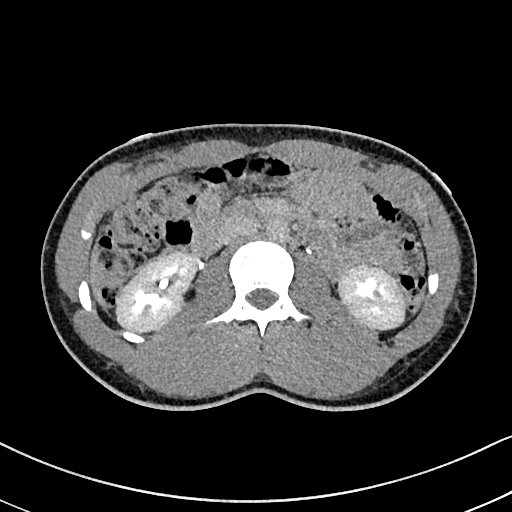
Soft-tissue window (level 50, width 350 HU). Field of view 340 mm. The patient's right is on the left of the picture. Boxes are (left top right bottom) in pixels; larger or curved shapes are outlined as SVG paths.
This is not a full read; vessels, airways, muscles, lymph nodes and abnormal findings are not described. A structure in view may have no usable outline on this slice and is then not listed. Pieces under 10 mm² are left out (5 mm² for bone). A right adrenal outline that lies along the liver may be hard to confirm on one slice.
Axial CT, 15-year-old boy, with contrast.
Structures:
- Liver: outline M95 244L97 245L95 260V274L97 286L101 299L107 309H104L99 303L93 293L90 284V264Z
- Large intestine: outline M102 235L108 236L118 247L142 253L147 258L145 264L131 275L120 287L112 307L106 304L101 294L98 279V239Z; (398 273 426 313)
- Small intestine: outline M256 155L275 156L305 168L343 174L389 198L401 210L406 224L419 239L424 273L399 271L394 276L381 267L359 264L346 269L334 283L330 282L301 229L288 215L294 202L292 198L276 190L251 191L227 197L218 215L221 246L205 258L192 251L177 249L149 260L146 253L120 245L107 233L99 231L101 225L113 220V212L122 203L167 176Z
- Right kidney: outline M173 253H188L198 258L195 273L183 295L182 307L156 330L134 332L123 328L118 323L115 310L118 294L142 269Z
- Duodenum: outline M266 198L284 200L287 205L286 212L275 213L270 211L250 209L241 211L225 219L223 218L224 210L232 204L248 200Z
- Spinal canal: (248 289 274 308)
- Left kidney: outline M357 267L376 268L390 275L396 282L404 300V317L400 325L386 330L373 329L359 322L349 312L339 293L338 286L342 275Z
- Bones: (79 282 91 310); (82 230 90 238); (123 332 143 342); outline M256 241L276 244L290 256L293 275L287 294L294 307L305 316L299 320L290 315L283 320H270L263 334L254 319L233 318L229 321H212L227 311L235 299V288L229 272L232 257L239 248Z with a hole M257 287H266L276 292L279 298L267 309L259 310L250 305L244 297Z; (428 274 438 293)
- Skin surface: outline M234 122L306 124L376 138L419 160L450 191L465 219L475 250L477 283L473 307L461 337L449 354L402 396L382 405L351 411L313 409L263 393L204 409H157L124 399L106 388L76 362L60 341L44 302L40 260L50 222L75 180L101 155L137 136L188 126Z